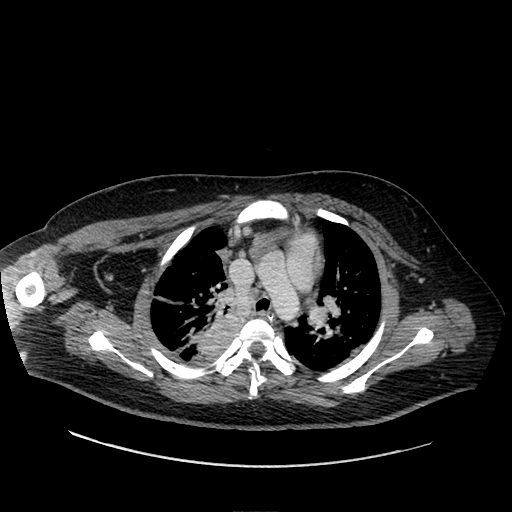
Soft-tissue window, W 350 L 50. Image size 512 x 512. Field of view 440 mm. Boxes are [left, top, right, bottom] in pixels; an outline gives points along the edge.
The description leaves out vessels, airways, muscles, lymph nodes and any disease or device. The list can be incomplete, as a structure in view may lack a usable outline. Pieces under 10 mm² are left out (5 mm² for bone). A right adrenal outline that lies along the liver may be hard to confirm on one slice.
CT, axial slice, 15 y, boy, with intravenous and oral contrast.
Structures:
[{"structure": "spinal canal", "location": ["[249, 342, 265, 357]"]},
{"structure": "right lung", "location": ["outline 207,228 217,228 225,236 225,244 214,251 221,261 224,278 208,288 201,308 204,323 199,328 191,326 181,338 182,343 170,349 158,338 152,327 152,302 157,300 174,305 183,302 157,294 156,285 177,254 with a hole 193,297 200,308 195,309 188,304 with a hole 195,314 198,316 196,319 187,324 183,323", "[182, 348, 192, 358]"]},
{"structure": "left lung", "location": ["outline 325,220 349,228 370,250 379,278 380,308 375,327 365,342 351,349 335,365 312,369 289,351 284,330 297,327 299,318 305,316 311,327 310,333 316,336 317,341 341,333 340,325 331,322 341,315 338,297 326,294 320,298 326,263 322,232"]},
{"structure": "esophagus", "location": ["[263, 311, 277, 325]"]},
{"structure": "bones", "location": ["[15, 272, 44, 307]", "outline 97,331 100,331 112,345 112,347 126,359 141,365 152,374 150,376 136,369 114,351 109,350 107,348 100,350 94,349 88,341 88,339", "outline 152,349 158,351 163,356 176,364 191,369 200,369 203,372 203,374 193,378 183,378 177,376 168,371 159,363 153,355", "outline 192,227 193,230 187,241 170,258 162,263 162,260 166,252 176,238 183,231", "outline 252,320 263,320 273,330 273,336 277,336 281,339 290,358 287,359 280,354 277,355 290,365 291,373 285,374 269,359 262,359 267,348 260,339 253,341 246,349 251,358 243,358 230,373 224,375 220,369 216,369 215,362 217,359 239,336 242,328 with a hole 238,347 240,349 237,354 226,361 225,359", "[238, 201, 286, 222]", "outline 254,363 259,368 259,374 264,378 264,380 256,387 257,391 255,395 251,394 250,392 251,372 249,371 249,369 254,365", "outline 320,209 343,218 347,223 332,221 319,215 318,210", "outline 382,324 382,333 375,349 358,368 345,377 333,381 322,381 319,379 324,375 346,364 359,354 373,338", "outline 423,327 430,330 433,334 432,338 427,343 417,343 411,345 401,355 375,369 366,379 364,383 364,388 362,390 351,392 344,391 343,388 345,386 366,374 383,361 403,350"]},
{"structure": "skin surface", "location": ["outline 314,170 359,172 384,179 405,190 428,211 492,290 503,310 503,318 485,368 470,389 376,425 346,429 240,431 184,425 126,413 36,377 27,369 16,345 1,293 2,246 38,229 75,200 129,180 162,174 275,176"]}]